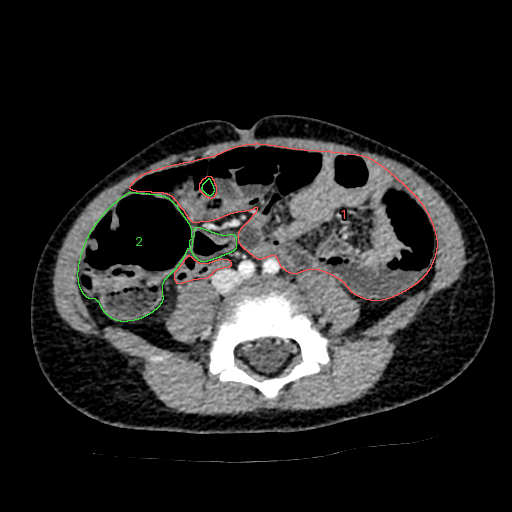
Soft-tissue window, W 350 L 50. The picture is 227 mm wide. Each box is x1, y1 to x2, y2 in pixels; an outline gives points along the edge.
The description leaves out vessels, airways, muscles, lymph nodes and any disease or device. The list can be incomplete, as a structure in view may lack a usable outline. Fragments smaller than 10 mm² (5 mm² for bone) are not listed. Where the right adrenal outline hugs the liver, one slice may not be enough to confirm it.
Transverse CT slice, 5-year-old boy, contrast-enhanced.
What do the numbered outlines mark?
1: small intestine
2: large intestine
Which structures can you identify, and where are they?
- Small intestine: outline [255, 143, 358, 154, 387, 169, 418, 198, 433, 224, 437, 248, 427, 273, 397, 295, 382, 300, 365, 299, 351, 292, 329, 273, 318, 269, 290, 273, 280, 266, 274, 255, 258, 259, 244, 249, 238, 242, 238, 232, 256, 207, 209, 221, 192, 222, 170, 195, 129, 188, 136, 178, 151, 170] with a hole [207, 176, 216, 186, 211, 198, 199, 189, 199, 184]; outline [188, 255, 200, 263, 208, 263, 218, 259, 228, 259, 230, 260, 231, 265, 229, 267, 219, 268, 215, 270, 211, 275, 206, 278, 199, 278, 182, 283, 176, 283, 174, 279, 174, 273]
- Large intestine: outline [128, 192, 169, 198, 189, 223, 192, 237, 195, 227, 222, 235, 234, 234, 236, 248, 207, 261, 198, 260, 188, 248, 162, 284, 160, 305, 141, 318, 120, 321, 108, 316, 94, 298, 82, 293, 77, 271, 80, 254, 91, 229, 102, 214]; x1=201 y1=178 x2=214 y2=195
- Bones: outline [274, 296, 280, 296, 289, 303, 292, 318, 300, 315, 305, 317, 310, 328, 326, 340, 328, 360, 324, 364, 317, 363, 318, 371, 286, 382, 273, 397, 267, 397, 251, 384, 222, 381, 219, 373, 211, 372, 210, 363, 221, 326, 235, 322, 239, 305, 245, 300, 263, 301] with a hole [264, 335, 292, 337, 300, 345, 303, 361, 285, 377, 258, 382, 234, 365, 233, 348, 240, 341]
- Skin surface: outline [279, 115, 322, 120, 389, 146, 429, 169, 464, 202, 483, 234, 494, 283, 490, 326, 473, 360, 448, 384, 421, 399, 379, 413, 302, 431, 203, 434, 139, 430, 109, 425, 73, 407, 44, 375, 34, 350, 31, 330, 31, 299, 36, 269, 60, 221, 100, 180, 175, 130, 204, 121, 245, 126]